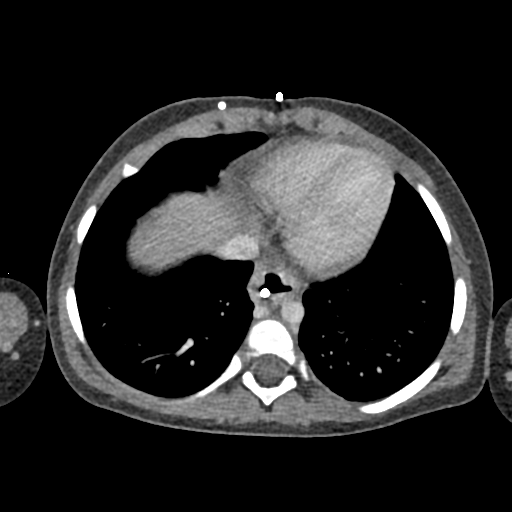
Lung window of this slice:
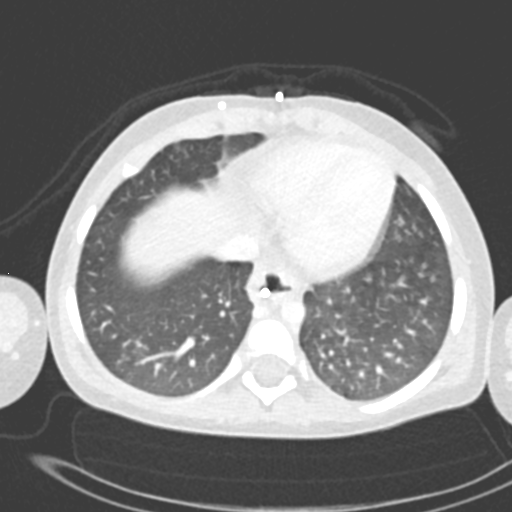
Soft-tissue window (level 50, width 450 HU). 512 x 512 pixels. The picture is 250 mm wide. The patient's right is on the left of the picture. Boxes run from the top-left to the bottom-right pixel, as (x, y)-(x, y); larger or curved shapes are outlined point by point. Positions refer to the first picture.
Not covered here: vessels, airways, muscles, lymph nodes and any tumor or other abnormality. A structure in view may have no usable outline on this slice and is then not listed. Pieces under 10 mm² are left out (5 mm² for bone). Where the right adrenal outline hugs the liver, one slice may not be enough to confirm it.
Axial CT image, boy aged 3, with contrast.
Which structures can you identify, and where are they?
Vertebral canal at (255, 356)-(283, 383). Right lung at outline (248, 132) (258, 132) (264, 140) (220, 165) (215, 180) (209, 182) (205, 179) (201, 189) (167, 191) (135, 218) (122, 244) (126, 267) (138, 278) (150, 282) (161, 280) (188, 262) (205, 256) (223, 262) (250, 262) (253, 268) (245, 290) (253, 308) (245, 335) (225, 368) (204, 387) (176, 397) (139, 389) (103, 365) (84, 332) (76, 299) (76, 273) (84, 239) (112, 191) (122, 181) (137, 174) (166, 145) (186, 138) with a hole (188, 337) (194, 339) (194, 345) (176, 358) (172, 352) with a hole (157, 353) (169, 355) (143, 364) (140, 362). The left lung is at outline (397, 176) (402, 177) (419, 195) (445, 244) (453, 279) (451, 317) (437, 354) (415, 378) (382, 397) (351, 400) (333, 391) (317, 377) (300, 348) (298, 333) (306, 312) (302, 297) (312, 284) (336, 278) (365, 259) (388, 213). Heart at outline (296, 137) (330, 138) (363, 145) (386, 160) (393, 177) (384, 217) (364, 254) (347, 269) (324, 278) (300, 275) (276, 262) (254, 238) (238, 196) (240, 176) (246, 164) (272, 144). Esophagus at (248, 267)-(299, 306). Liver at outline (230, 186) (235, 189) (246, 233) (237, 233) (211, 250) (194, 251) (158, 269) (146, 268) (133, 261) (129, 252) (130, 240) (150, 213) (181, 194) (217, 192). Bone at outline (69, 290) (73, 292) (75, 298) (77, 313) (82, 332) (81, 337) (79, 337) (74, 330) (68, 316) (68, 311) (66, 307) (66, 295); (77, 207)-(95, 241); (124, 165)-(135, 174); outline (235, 357) (237, 357) (240, 361) (239, 369) (228, 379) (220, 383) (210, 391) (202, 394) (201, 392) (213, 384) (226, 371); outline (246, 373) (249, 373) (253, 377) (255, 382) (262, 388) (274, 388) (278, 386) (288, 376) (293, 378) (295, 384) (293, 387) (282, 393) (269, 403) (265, 403) (245, 384) (243, 377); (249, 320)-(294, 362); (300, 361)-(307, 379); outline (435, 363) (438, 364) (438, 368) (435, 374) (421, 389) (407, 399) (379, 412) (369, 413) (363, 410) (365, 406) (384, 400) (401, 390); outline (420, 187) (423, 187) (427, 190) (439, 206) (449, 229) (449, 240) (446, 240) (442, 234) (432, 213) (419, 191); (452, 280)-(465, 331). Body surface (skin) at outline (206, 96) (272, 96) (276, 100) (287, 96) (319, 96) (352, 102) (388, 116) (416, 136) (439, 159) (461, 191) (481, 233) (493, 288) (498, 296) (511, 303) (510, 417) (490, 399) (481, 396) (386, 427) (348, 435) (260, 437) (204, 433) (155, 425) (99, 407) (79, 395) (51, 363) (44, 365) (19, 395) (1, 403) (1, 279) (40, 286) (48, 274) (66, 215) (86, 177) (108, 147) (147, 114) (175, 102).